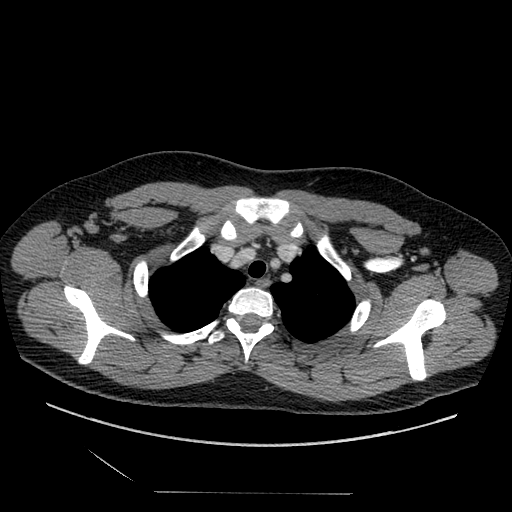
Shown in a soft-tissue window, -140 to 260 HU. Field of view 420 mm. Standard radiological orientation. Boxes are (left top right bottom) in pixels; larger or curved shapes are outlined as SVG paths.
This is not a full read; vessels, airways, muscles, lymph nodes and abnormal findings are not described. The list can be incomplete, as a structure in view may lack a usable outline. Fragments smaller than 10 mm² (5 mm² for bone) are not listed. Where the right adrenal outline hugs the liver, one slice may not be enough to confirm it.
CT, axial slice, boy, 15 years old, with intravenous and oral contrast.
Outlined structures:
Spinal canal at (239 313 260 331). The right lung is at outline M199 248H206L220 264L241 273L245 281L221 304L214 319L190 331H178L167 325L156 312L150 298V280L160 269L175 264Z. The left lung is at outline M307 250L317 254L337 271L345 281L354 304L349 318L336 331L314 341H303L288 330L282 319V310L271 291L272 285L279 282L288 284L293 280L290 267Z. The esophagus is at (254 276 272 287). The bones are at outline M66 286L84 291L91 300L96 313L103 322L117 330L129 334L133 339L131 340L118 334H106L100 339L91 360L87 363H81L79 358L83 353L88 338L86 323L84 315L80 309L72 305L67 300L64 293V288Z; (134 262 148 296); outline M213 322L216 323L215 325L204 337L197 339L191 343H173L164 337L165 335L187 334L199 330Z; outline M195 228L198 229L204 238L201 244L179 258L173 260L171 258L173 251L190 235Z; (208 331 223 343); (221 221 236 239); outline M230 318H233L237 322L240 327V331L245 334L256 333L265 323H268L273 326V329L271 332L262 337L254 344L246 359L241 342L236 335L228 328L226 324Z; (229 288 271 316); (236 198 288 223); (291 223 302 237); outline M325 236L331 247L337 254H339L341 261L349 268V279H347L320 252L318 248V243Z; (351 301 369 331); outline M424 300L439 302L443 306L445 318L438 326L427 329L421 335L420 340L426 375L422 379H414L409 372L405 348L401 342H390L376 347L375 344L407 323L416 308Z. The skin surface is at outline M166 150L200 152L265 170L328 166L373 170L396 178L482 222L510 249L511 271L510 290L499 332L479 378L465 389L402 411L372 415H310L273 409L147 407L121 403L73 389L29 365L18 349L2 295V234L31 204L53 188L129 158Z.